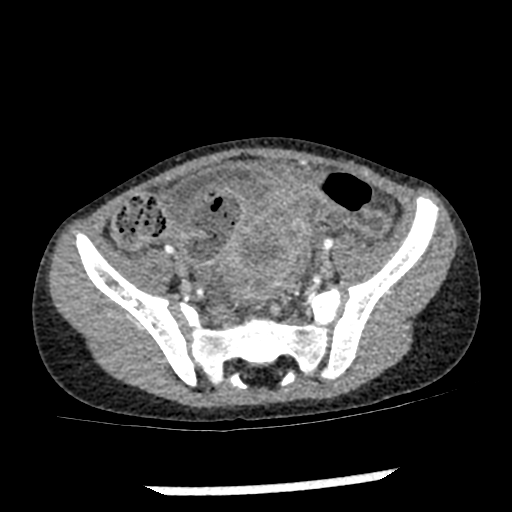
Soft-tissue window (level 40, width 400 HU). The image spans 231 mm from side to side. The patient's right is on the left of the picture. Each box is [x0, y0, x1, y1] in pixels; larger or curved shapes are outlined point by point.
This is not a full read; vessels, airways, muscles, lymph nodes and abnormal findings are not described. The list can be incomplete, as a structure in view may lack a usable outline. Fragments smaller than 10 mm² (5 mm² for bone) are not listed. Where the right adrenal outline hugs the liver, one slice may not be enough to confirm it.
Transverse CT slice, male aged 4, with intravenous contrast.
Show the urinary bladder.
Outline 234,164 251,168 256,173 258,182 256,184 231,183 208,186 195,196 187,220 184,223 180,225 176,224 170,218 166,210 165,199 174,186 194,174.
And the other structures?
Large intestine: outline 141,191 153,192 162,200 163,210 170,221 170,232 160,241 140,251 131,251 121,247 111,239 109,223 115,209 130,195; outline 273,162 322,166 356,174 378,191 394,226 387,235 376,240 363,239 347,230 322,230 305,273 288,294 268,305 244,305 222,287 220,268 244,219 246,203
Small intestine: outline 224,186 234,188 242,195 245,201 242,217 217,267 212,271 197,270 188,265 178,254 175,244 176,229 187,223 194,202 201,192 211,187
Bones: outline 79,233 86,236 107,263 137,289 167,300 167,309 178,325 185,340 187,355 193,364 194,385 185,382 175,372 157,342 139,321 101,291 89,278 76,245; outline 182,302 195,310 199,326 204,330 223,331 244,326 252,320 324,328 327,338 324,352 317,364 308,371 301,369 297,359 289,353 281,353 271,361 263,362 233,356 221,363 221,379 215,382 192,353 192,334 196,327 190,325 186,319 181,310; [230, 374, 245, 388]; [282, 372, 294, 385]; [309, 289, 340, 324]; outline 420,197 430,200 438,209 428,244 414,264 374,304 349,365 333,378 324,377 322,373 328,367 334,328 349,299 348,288 372,278 401,247 412,227 417,209 416,201
Skin surface: outline 255,137 295,138 324,144 422,180 445,197 469,236 479,274 479,316 464,354 446,374 418,391 356,409 287,419 221,423 161,421 110,413 70,395 46,369 36,345 32,321 32,298 38,267 56,230 88,203 162,160 209,144